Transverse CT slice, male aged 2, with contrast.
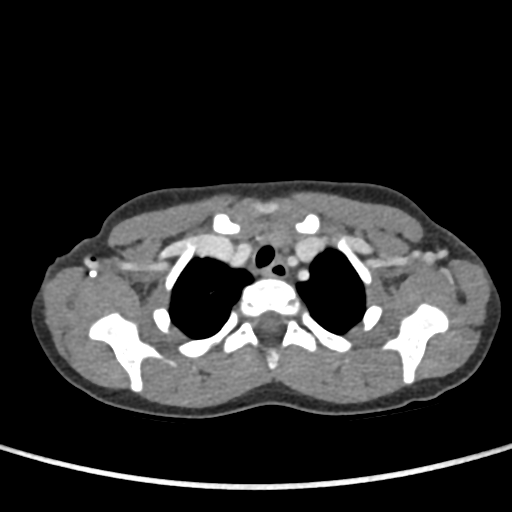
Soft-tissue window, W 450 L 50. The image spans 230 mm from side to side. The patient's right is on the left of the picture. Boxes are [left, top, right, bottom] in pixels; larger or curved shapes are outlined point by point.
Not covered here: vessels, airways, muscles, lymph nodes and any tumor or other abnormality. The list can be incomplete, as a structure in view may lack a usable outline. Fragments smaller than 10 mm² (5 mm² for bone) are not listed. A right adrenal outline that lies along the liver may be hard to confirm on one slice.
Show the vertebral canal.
At [258, 314, 283, 342].
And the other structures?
Right lung: outline 196,258 207,258 233,270 243,270 251,278 251,281 242,287 220,328 213,334 200,338 185,333 170,316 174,286 184,269
Left lung: outline 327,250 335,250 342,254 363,286 363,314 342,333 330,331 311,315 297,287 310,279 312,263
Esophagus: [262, 262, 288, 278]
Bone: outline 112,313 117,313 125,320 133,323 136,327 139,340 153,348 160,356 147,356 141,360 139,366 141,389 138,391 131,387 129,374 117,360 112,347 102,340 92,339 89,336 90,328 98,320; [153, 308, 169, 332]; outline 194,244 196,244 196,247 191,257 180,271 171,287 168,289 166,287 166,279 172,268 180,258 185,247; outline 232,313 235,313 237,316 237,321 235,325 219,341 213,343 201,355 190,357 180,351 180,346 185,343 195,340 204,340 217,334 228,321; [213, 214, 239, 234]; outline 244,323 248,323 251,326 257,342 255,344 247,342 232,351 225,351 224,344 226,339 236,332; [241, 279, 298, 315]; outline 291,321 294,321 301,329 312,336 315,342 314,350 311,351 294,343 290,343 285,346 283,345 283,340 287,331 288,323; [296, 214, 319, 233]; outline 304,313 306,313 313,321 324,330 346,340 350,344 349,347 345,351 340,352 323,344 303,322 302,317; outline 342,238 345,238 352,253 369,272 371,279 369,283 366,283 362,279 346,254 338,247 338,242; [363, 306, 381, 330]; outline 422,304 427,304 440,310 447,318 448,326 443,332 437,332 428,338 423,355 414,370 413,380 408,383 404,381 403,362 400,353 396,349 384,348 384,346 399,335 402,321
Body surface (skin): outline 280,180 361,182 392,189 411,200 476,254 497,291 499,320 486,355 470,376 441,395 378,413 319,415 266,406 220,417 188,419 114,407 80,390 55,368 33,327 35,296 53,262 91,235 117,208 135,197 160,189